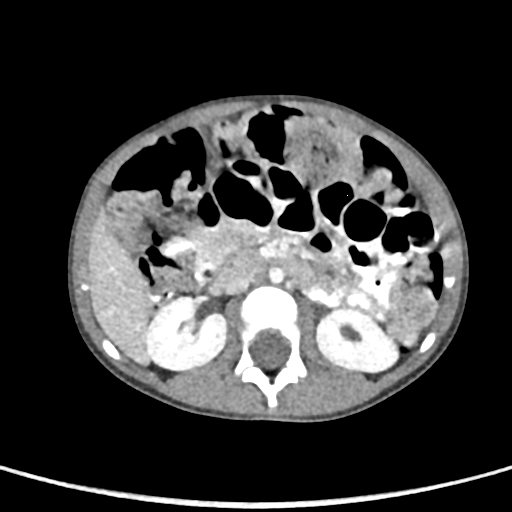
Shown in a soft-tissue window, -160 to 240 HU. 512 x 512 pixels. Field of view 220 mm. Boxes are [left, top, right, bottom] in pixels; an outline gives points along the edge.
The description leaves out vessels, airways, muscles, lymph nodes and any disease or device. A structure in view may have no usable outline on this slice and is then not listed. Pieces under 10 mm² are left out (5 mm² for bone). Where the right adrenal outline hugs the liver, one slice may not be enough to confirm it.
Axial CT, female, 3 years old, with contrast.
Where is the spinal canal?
Outline 266,328 274,328 280,331 286,337 289,344 289,355 286,362 276,368 265,368 258,365 252,359 250,354 249,345 251,339 260,330.
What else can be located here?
Liver: outline 100,212 114,242 143,283 147,300 144,345 149,365 146,367 118,348 98,322 92,308 89,248
Large intestine: outline 267,103 299,108 377,138 404,164 418,194 418,202 408,206 383,206 366,197 345,178 309,188 288,167 277,163 261,165 244,156 232,157 213,173 191,202 181,231 160,243 159,251 165,258 187,252 193,271 193,285 151,314 144,280 116,241 106,219 107,191 113,174 136,151 162,134 189,125 207,124; outline 432,250 441,252 444,261 443,287 437,310 424,331 404,331 393,339 386,330 386,323 391,313 398,279 416,257
Right kidney: outline 179,296 187,296 194,300 196,323 191,332 193,336 199,332 204,320 212,313 223,316 226,328 225,344 214,358 200,367 181,371 157,365 147,350 150,323 165,305
Small intestine: outline 240,157 262,167 271,164 285,167 309,190 346,180 364,198 378,206 397,209 420,205 426,210 437,232 439,246 418,253 400,273 383,325 353,307 339,306 321,315 315,311 304,296 304,290 316,282 317,271 311,262 309,248 298,237 276,236 255,247 240,247 224,258 210,281 198,287 187,250 167,257 162,254 160,246 182,232 190,206 213,175 226,162
Duodenum: outline 245,248 256,250 267,259 292,256 305,260 313,267 316,278 310,285 298,287 281,268 273,266 250,279 234,277 222,286 213,284 213,280 226,259 238,250
Left kidney: outline 343,308 366,314 391,339 398,351 397,359 392,365 377,372 362,372 338,365 322,354 316,339 318,324 328,314
Spleen: [398, 332, 418, 346]
Bones: [104, 343, 116, 356]; outline 265,286 284,291 295,304 295,324 299,334 298,353 304,368 301,377 288,383 277,393 273,404 254,383 244,380 237,371 237,365 245,351 243,333 246,325 242,307 250,293 with a hole 268,327 278,329 292,345 285,367 272,381 253,364 247,353 247,343 250,339 261,329; [423, 336, 432, 348]; [445, 278, 453, 287]
Skin surface: outline 226,96 311,96 352,108 416,150 433,167 453,199 465,234 469,264 467,293 457,328 443,352 426,371 396,393 366,409 313,423 238,421 192,413 155,399 119,379 96,358 80,334 68,295 66,262 76,209 91,176 111,154 141,132 181,110